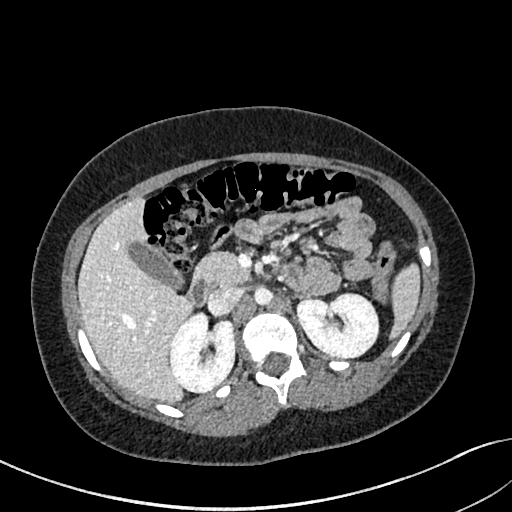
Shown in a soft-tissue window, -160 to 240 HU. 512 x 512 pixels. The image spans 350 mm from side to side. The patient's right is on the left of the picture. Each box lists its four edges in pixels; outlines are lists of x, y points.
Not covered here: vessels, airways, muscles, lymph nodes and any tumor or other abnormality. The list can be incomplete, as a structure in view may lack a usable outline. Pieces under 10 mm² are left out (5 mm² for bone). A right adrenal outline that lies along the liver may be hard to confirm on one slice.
Axial CT, female, 10 years old, with contrast.
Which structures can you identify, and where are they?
The spinal canal is at left=262, top=352, right=290, bottom=375. Liver: outline (136, 199) (143, 201) (140, 215) (143, 237) (130, 237) (125, 242) (123, 247) (127, 261) (149, 279) (185, 297) (192, 306) (192, 311) (174, 330) (166, 351) (169, 372) (183, 393) (177, 402) (147, 399) (124, 388) (96, 353) (80, 311) (78, 280) (90, 239) (112, 211). Gallbladder: outline (132, 240) (145, 242) (159, 253) (176, 271) (181, 280) (180, 283) (175, 287) (168, 287) (139, 270) (131, 262) (126, 252) (126, 247). The spleen is at left=389, top=263, right=419, bottom=339. Pancreas: left=196, top=252, right=249, bottom=286. Duodenum: outline (194, 272) (207, 281) (218, 286) (216, 289) (208, 294) (205, 303) (200, 307) (196, 306) (193, 303) (188, 293). Small intestine at outline (348, 196) (360, 198) (362, 211) (377, 228) (369, 257) (373, 269) (363, 279) (345, 279) (333, 292) (297, 296) (282, 277) (280, 265) (282, 262) (303, 265) (311, 255) (320, 255) (340, 272) (343, 263) (353, 254) (322, 240) (339, 230) (337, 216) (288, 225) (259, 246) (233, 236) (211, 249) (209, 247) (216, 228) (224, 221) (234, 223) (240, 218) (256, 219) (300, 209) (328, 208). Large intestine: outline (239, 160) (342, 170) (356, 176) (356, 188) (330, 205) (299, 205) (256, 214) (248, 213) (241, 200) (231, 201) (220, 218) (191, 230) (187, 247) (193, 268) (188, 273) (181, 272) (146, 238) (143, 224) (146, 200) (170, 184) (188, 187) (207, 172); left=370, top=238, right=397, bottom=304. The right kidney is at outline (199, 313) (207, 317) (209, 330) (219, 321) (231, 322) (235, 358) (230, 372) (218, 385) (208, 391) (195, 393) (182, 387) (176, 380) (170, 366) (169, 349) (179, 327) (188, 318). Left kidney: outline (346, 293) (359, 294) (368, 299) (378, 320) (375, 341) (364, 353) (354, 358) (336, 357) (319, 349) (308, 337) (296, 313) (296, 306) (301, 300) (320, 299) (330, 303). Bones at outline (80, 330) (84, 333) (92, 349) (96, 361) (98, 363) (99, 369) (96, 369) (90, 364) (82, 351) (78, 338) (78, 333); outline (159, 404) (171, 406) (180, 411) (182, 414) (178, 417) (167, 415) (157, 408) (157, 405); left=216, top=385, right=229, bottom=397; outline (261, 314) (278, 314) (287, 320) (295, 333) (295, 350) (305, 373) (290, 382) (285, 396) (285, 403) (281, 403) (278, 400) (278, 395) (273, 388) (258, 382) (256, 374) (260, 371) (265, 375) (279, 379) (289, 369) (291, 356) (280, 351) (271, 350) (262, 358) (261, 362) (255, 361) (244, 342) (243, 335) (246, 325); left=330, top=361, right=348, bottom=370; left=392, top=332, right=409, bottom=356; left=420, top=247, right=429, bottom=265. The skin surface is at outline (246, 106) (296, 108) (350, 124) (397, 153) (441, 192) (463, 228) (473, 261) (473, 296) (455, 359) (441, 387) (422, 407) (395, 425) (355, 443) (239, 468) (169, 463) (127, 455) (100, 443) (80, 428) (66, 412) (48, 381) (36, 342) (30, 300) (38, 245) (68, 185) (82, 167) (108, 145) (137, 128) (167, 118) (216, 108).